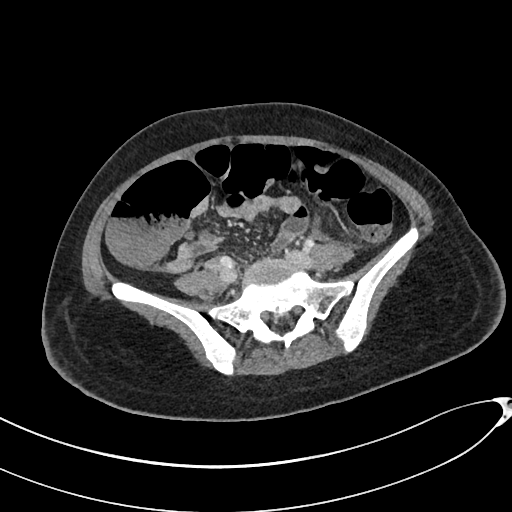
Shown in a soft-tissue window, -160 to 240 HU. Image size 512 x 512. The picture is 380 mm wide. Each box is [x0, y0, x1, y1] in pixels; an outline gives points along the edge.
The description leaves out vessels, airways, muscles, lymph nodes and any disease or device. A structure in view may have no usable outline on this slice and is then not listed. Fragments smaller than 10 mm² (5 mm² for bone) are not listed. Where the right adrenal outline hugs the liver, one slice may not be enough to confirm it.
Transverse CT slice, girl, 15 years old, with contrast.
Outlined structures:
Small intestine: outline 204,228 207,228 218,236 222,236 224,238 222,243 216,249 196,257 192,267 189,270 177,274 166,272 163,268 163,265 164,263 174,260 177,257 178,246 183,240 185,234 188,231 195,233; outline 217,143 228,144 229,164 226,171 218,179 213,180 190,157 190,155 204,146; outline 207,197 209,198 209,206 207,209 199,215 192,217 194,209; outline 232,194 238,194 250,201 265,195 270,197 295,195 306,205 311,217 315,212 321,215 322,231 330,239 319,241 307,235 302,235 283,252 276,255 272,254 269,250 270,244 278,233 280,224 290,215 270,207 260,212 251,222 234,217 221,217 215,207 222,203 225,195. The large intestine is at outline 179,157 188,158 209,178 211,193 194,207 188,228 159,260 162,271 124,265 110,254 104,240 106,221 114,203 142,173; outline 235,142 313,145 354,160 364,170 370,187 380,184 391,193 395,213 390,235 378,243 366,241 348,219 344,199 317,199 290,182 274,183 252,199 238,193 225,193 220,181 230,167 231,145. Bones: outline 116,283 126,284 170,303 196,311 233,349 234,355 231,361 232,372 224,373 214,367 206,356 199,338 180,319 152,305 116,297 112,290 113,285; outline 297,272 303,272 321,284 350,281 353,285 348,294 332,305 325,318 314,317 313,327 293,339 287,347 282,339 262,341 255,337 251,329 241,332 227,321 214,318 209,312 215,307 226,306 239,299 250,284 276,285 with a hole 296,304 306,310 294,329 283,337 272,332 260,319 260,313 265,309 281,313; outline 413,228 417,231 417,239 378,282 369,301 365,328 361,339 353,349 348,351 345,348 344,340 337,330 355,295 358,282. The skin surface is at outline 262,102 303,104 340,116 387,140 435,175 499,268 505,304 497,325 476,347 446,363 346,401 272,419 162,419 117,409 82,392 51,365 42,340 42,308 52,261 64,227 80,197 115,151 150,124 180,112.